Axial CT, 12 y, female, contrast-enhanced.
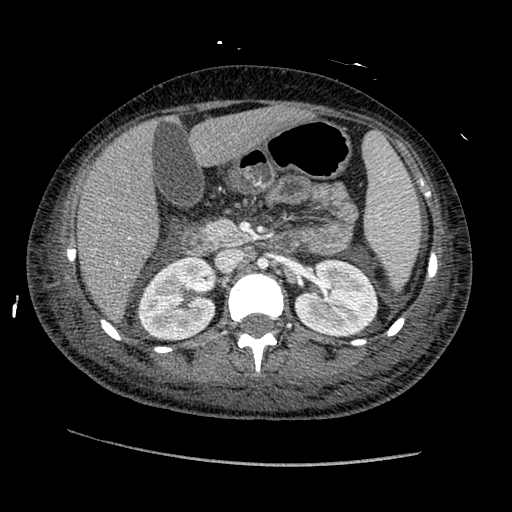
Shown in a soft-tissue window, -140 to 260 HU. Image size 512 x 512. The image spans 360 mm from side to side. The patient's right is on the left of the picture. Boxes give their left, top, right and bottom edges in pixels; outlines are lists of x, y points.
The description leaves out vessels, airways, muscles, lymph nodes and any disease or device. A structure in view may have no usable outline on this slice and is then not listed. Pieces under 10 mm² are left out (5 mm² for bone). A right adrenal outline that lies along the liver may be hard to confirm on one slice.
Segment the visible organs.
| Label | Position |
|---|---|
| Liver | outline (270, 105) (301, 108) (314, 112) (316, 116) (291, 123) (253, 147) (214, 165) (202, 164) (190, 136) (178, 123) (164, 119) (155, 124) (150, 142) (150, 173) (156, 193) (159, 234) (128, 294) (123, 321) (111, 320) (98, 307) (86, 287) (76, 242) (80, 196) (101, 153) (130, 127) (164, 114) (183, 115) (191, 128) (209, 118) |
| Right kidney | outline (190, 256) (201, 258) (212, 267) (212, 280) (205, 292) (215, 305) (213, 316) (195, 335) (180, 339) (156, 337) (149, 333) (140, 321) (138, 310) (142, 294) (149, 282) (165, 266) |
| Gallbladder | outline (162, 122) (171, 122) (183, 130) (200, 168) (202, 190) (198, 200) (191, 205) (182, 206) (168, 199) (154, 179) (152, 169) (153, 138) (157, 126) |
| Large intestine | left=166, top=212, right=186, bottom=234 |
| Duodenum | left=181, top=228, right=208, bottom=256; left=272, top=230, right=298, bottom=253 |
| Pancreas | left=206, top=218, right=250, bottom=248 |
| Stomach | outline (309, 121) (327, 122) (346, 135) (350, 156) (338, 175) (316, 178) (289, 165) (275, 174) (270, 183) (258, 192) (249, 193) (232, 184) (230, 170) (238, 158) (262, 146) (287, 128) |
| Spinal canal | left=240, top=313, right=271, bottom=337 |
| Small intestine | outline (298, 174) (305, 176) (312, 184) (338, 180) (350, 195) (358, 217) (351, 241) (345, 249) (336, 253) (319, 253) (304, 248) (301, 231) (326, 224) (332, 217) (329, 211) (320, 209) (307, 200) (294, 204) (282, 202) (274, 207) (266, 202) (267, 194) (280, 178) |
| Left kidney | outline (327, 259) (345, 262) (360, 270) (375, 292) (375, 315) (354, 333) (333, 335) (314, 330) (303, 322) (296, 310) (294, 303) (301, 294) (319, 290) (314, 265) |
| Spleen | outline (374, 128) (383, 134) (405, 166) (420, 211) (417, 255) (399, 288) (394, 287) (385, 265) (370, 246) (364, 232) (368, 177) (361, 145) (364, 135) |
| Bones | left=67, top=249, right=75, bottom=260; left=101, top=320, right=120, bottom=339; left=155, top=347, right=171, bottom=352; left=228, top=274, right=282, bottom=321; outline (245, 333) (254, 339) (259, 339) (266, 333) (270, 333) (276, 341) (274, 345) (267, 344) (264, 347) (258, 371) (255, 367) (252, 349) (249, 346) (240, 347) (237, 344) (239, 339); left=352, top=340, right=365, bottom=345; left=387, top=318, right=403, bottom=335; left=428, top=254, right=437, bottom=276 |
| Skin surface | outline (230, 64) (292, 68) (327, 76) (360, 90) (409, 123) (434, 150) (453, 183) (471, 246) (471, 287) (467, 306) (455, 334) (432, 367) (407, 390) (380, 405) (344, 417) (307, 421) (218, 419) (150, 407) (105, 389) (83, 373) (52, 342) (36, 315) (26, 279) (28, 238) (46, 187) (69, 150) (103, 118) (147, 89) (188, 72) |